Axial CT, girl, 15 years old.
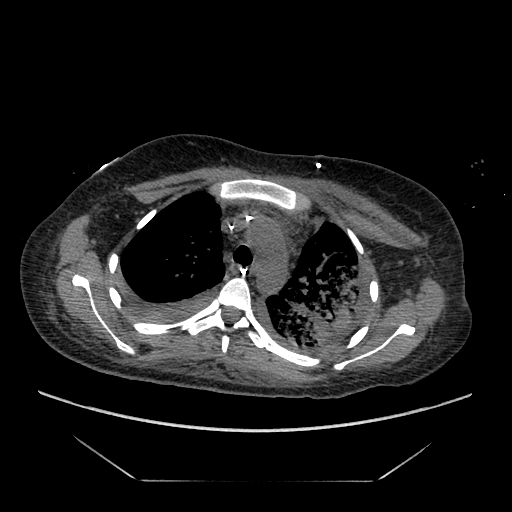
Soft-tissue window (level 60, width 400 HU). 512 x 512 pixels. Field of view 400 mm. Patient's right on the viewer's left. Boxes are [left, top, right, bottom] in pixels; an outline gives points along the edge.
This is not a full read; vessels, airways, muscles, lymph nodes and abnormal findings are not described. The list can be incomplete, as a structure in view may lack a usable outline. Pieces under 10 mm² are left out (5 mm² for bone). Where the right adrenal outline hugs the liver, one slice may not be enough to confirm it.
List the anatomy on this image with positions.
[{"structure": "right lung", "location": ["outline 193,192 209,194 219,206 223,277 218,283 190,297 176,301 148,301 138,295 124,277 120,265 122,252 161,210"]},
{"structure": "spinal canal", "location": ["outline 225,306 234,306 240,311 241,314 237,321 227,323 222,319 221,312 223,307"]},
{"structure": "esophagus", "location": ["outline 233,264 249,266 252,268 253,273 248,278 234,275 230,273 228,270 228,267"]},
{"structure": "left lung", "location": ["outline 325,220 341,227 351,241 358,258 357,274 345,296 333,309 313,318 310,336 297,341 274,329 265,302 286,281 292,258 303,236"]},
{"structure": "skeleton", "location": ["outline 76,275 81,276 88,281 89,287 95,295 93,299 94,303 100,309 102,321 109,328 110,333 127,345 132,350 131,352 118,347 116,341 106,334 106,329 101,324 97,314 91,305 92,303 88,292 83,286 75,285 72,282 73,277", "[109, 255, 117, 271]", "[110, 288, 120, 306]", "outline 235,278 240,278 245,282 249,293 251,313 266,333 283,348 316,359 317,362 314,365 300,365 264,347 257,346 249,335 257,332 251,323 242,327 235,326 246,315 246,312 233,305 221,303 218,306 223,327 213,325 195,334 190,333 180,325 174,325 162,333 155,334 141,333 136,329 135,325 138,323 174,325 190,318 214,301 224,286", "[137, 211, 155, 227]", "outline 237,180 262,180 281,186 292,191 295,194 295,204 293,207 287,208 272,201 253,197 223,197 221,195 222,185 225,182 232,182", "[222, 336, 228, 351]", "outline 402,324 407,324 411,326 414,329 413,333 410,335 404,333 397,334 390,342 387,343 387,345 385,345 382,348 350,361 340,369 336,368 335,366 337,364 347,361 358,352 372,346 381,345 389,339", "[348, 231, 363, 252]", "outline 364,327 367,328 367,331 364,336 355,345 350,347 349,343 354,334", "[370, 282, 377, 300]"]},
{"structure": "outer skin contour", "location": ["outline 176,134 214,136 274,154 331,156 368,162 402,174 430,191 449,212 461,239 465,296 471,312 471,326 461,348 440,368 413,383 373,387 335,399 248,397 134,381 95,371 58,353 38,333 24,303 20,262 26,241 35,228 97,169 142,144"]}]